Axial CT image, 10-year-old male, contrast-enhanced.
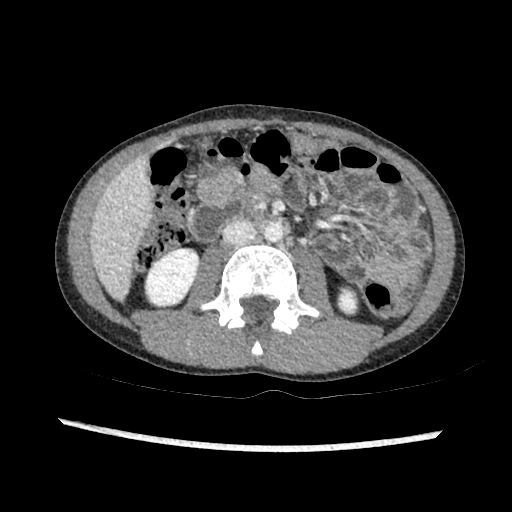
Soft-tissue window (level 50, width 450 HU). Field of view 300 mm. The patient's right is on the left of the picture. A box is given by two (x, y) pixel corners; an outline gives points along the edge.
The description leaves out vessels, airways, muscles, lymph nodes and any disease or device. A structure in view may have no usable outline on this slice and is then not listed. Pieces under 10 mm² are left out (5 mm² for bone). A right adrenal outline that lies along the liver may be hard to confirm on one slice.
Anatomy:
[{"structure": "liver", "location": ["outline (172, 139) (170, 143) (154, 149) (145, 163) (151, 210) (133, 252) (127, 292) (119, 300) (102, 284) (93, 264) (90, 247) (93, 215) (104, 190) (124, 168) (145, 152)"]},
{"structure": "large bowel", "location": ["outline (170, 145) (183, 148) (189, 158) (189, 165) (181, 176) (181, 182) (189, 194) (189, 207) (185, 215) (187, 240) (160, 255) (146, 270) (137, 271) (133, 264) (135, 253) (152, 217) (154, 205) (147, 163) (154, 151)", "(199, 135)-(213, 151)", "outline (293, 131) (299, 132) (309, 137) (334, 140) (339, 142) (340, 145) (339, 147) (332, 145) (323, 147) (315, 154) (297, 153) (294, 150) (292, 142) (288, 136) (288, 133)", "outline (369, 282) (382, 284) (399, 296) (409, 301) (411, 303) (411, 306) (407, 313) (402, 316) (391, 316) (386, 318) (376, 315) (368, 306) (363, 296) (363, 288)"]},
{"structure": "right kidney", "location": ["outline (181, 248) (191, 248) (198, 255) (197, 269) (191, 285) (182, 299) (177, 303) (169, 306) (154, 305) (148, 300) (145, 292) (147, 274) (154, 263) (162, 256)"]},
{"structure": "duodenum", "location": ["outline (237, 196) (244, 196) (253, 201) (255, 209) (259, 215) (259, 221) (257, 223) (244, 220) (232, 220) (224, 226) (214, 239) (210, 241) (202, 242) (193, 237) (191, 234) (191, 221) (193, 214) (199, 205) (218, 206)"]},
{"structure": "small bowel", "location": ["outline (267, 128) (284, 132) (296, 156) (314, 156) (326, 147) (359, 146) (373, 152) (381, 161) (392, 163) (410, 182) (419, 196) (420, 220) (431, 243) (431, 251) (411, 296) (404, 297) (374, 279) (362, 283) (348, 281) (315, 252) (310, 243) (319, 234) (332, 233) (338, 241) (349, 243) (369, 235) (378, 227) (364, 210) (332, 199) (322, 188) (307, 191) (307, 204) (301, 212) (270, 194) (262, 200) (235, 195) (220, 204) (207, 203) (198, 197) (196, 184) (203, 153) (224, 135) (238, 139) (247, 149) (253, 137)"]},
{"structure": "left kidney", "location": ["outline (342, 286) (351, 287) (357, 294) (358, 306) (356, 311) (352, 315) (345, 314) (338, 307) (337, 296)"]},
{"structure": "bone", "location": ["outline (258, 245) (279, 249) (288, 256) (295, 273) (298, 297) (318, 312) (316, 316) (301, 314) (297, 318) (296, 327) (289, 333) (272, 326) (279, 301) (266, 294) (251, 293) (239, 300) (243, 309) (243, 324) (239, 327) (220, 324) (219, 312) (215, 308) (205, 309) (202, 306) (220, 294) (224, 268) (233, 254) (244, 246)", "(252, 343)-(261, 354)"]},
{"structure": "body surface (skin)", "location": ["outline (231, 104) (277, 106) (340, 116) (400, 147) (435, 178) (459, 221) (465, 261) (455, 306) (446, 322) (428, 341) (387, 365) (332, 381) (290, 381) (257, 373) (194, 375) (164, 369) (122, 351) (94, 333) (74, 313) (58, 282) (55, 246) (62, 212) (83, 175) (111, 149) (141, 132) (199, 110)"]}]